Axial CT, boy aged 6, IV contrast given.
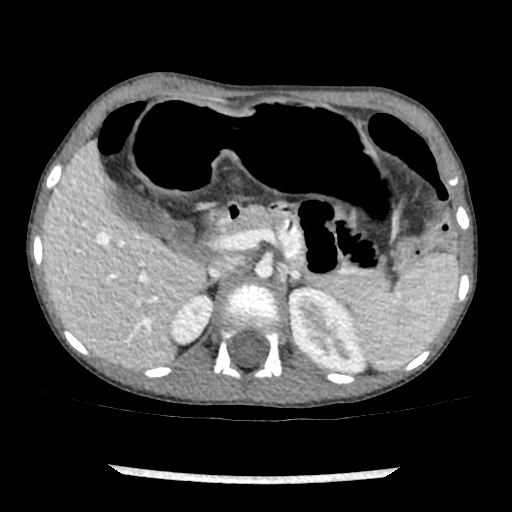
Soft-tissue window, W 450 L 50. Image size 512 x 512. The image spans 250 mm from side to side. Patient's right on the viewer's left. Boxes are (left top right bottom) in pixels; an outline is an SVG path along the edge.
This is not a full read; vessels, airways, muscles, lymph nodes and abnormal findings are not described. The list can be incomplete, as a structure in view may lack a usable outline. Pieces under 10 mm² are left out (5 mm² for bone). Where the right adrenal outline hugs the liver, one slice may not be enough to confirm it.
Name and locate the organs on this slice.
The liver is at outline M93 140L101 168L114 182L105 191L107 205L130 226L159 240L177 254L199 262L205 271L199 290L173 313L167 331L176 352L172 361L162 365L126 367L102 357L67 327L48 293L43 263V230L48 205L69 161Z. Large intestine at outline M140 98L147 100L148 104L135 120L124 150L116 157L110 159L104 157L100 152L97 141V131L101 121L117 106L130 100Z; outline M378 111L400 117L419 131L431 145L449 189V208L458 240L456 253L444 249L430 251L401 274L396 270L398 241L404 235L418 236L423 232L432 216V197L425 184L371 144L366 134L365 121L369 114Z. Gallbladder at outline M113 187L120 188L146 200L177 220L189 222L194 229L192 242L186 246H176L136 228L108 203L106 198L107 192Z. Stomach at outline M162 97L186 98L227 108H239L261 98L287 97L322 102L343 110L355 120L395 186L396 202L390 223L384 229L373 230L357 211L331 199L268 191L226 155L218 159L215 180L204 191L178 196L151 189L136 175L130 162L129 145L132 132L144 111Z. Right kidney: (170 296 212 343). Right adrenal gland at (200 278 216 291). Duodenum: (201 201 242 227). Pancreas at outline M249 205L263 206L267 211L269 224L262 227L247 228L232 233H228L229 225L239 220L243 215L246 206Z; outline M377 272H383L385 274L388 282L387 290L379 297L355 310L351 309L326 291L314 287L308 281L309 278L320 280L334 274L366 276Z. Spinal canal: (230 331 267 366). Small intestine: outline M309 198L327 200L342 210L379 248L386 260L384 268L369 274L335 271L323 277H309L295 269L282 253L269 206L272 202H296Z. Left kidney at outline M302 287L323 292L349 312L366 362L363 371L346 373L324 367L313 361L296 345L290 324L289 295L292 290Z. Spleen at outline M436 253L454 255L458 266L453 301L445 320L432 339L412 358L390 370L374 368L366 358L358 336L357 315L386 295L418 261Z. Bones at (33 237 42 263); (46 166 61 187); (65 331 87 354); (145 367 170 377); (214 343 239 377); (227 285 277 325); outline M272 333H275L277 335V353L281 371L278 375H274L273 373L270 376L260 377L256 374L264 368V364L269 355L271 347L270 341L266 335Z; (328 373 353 383); (406 351 428 370); (449 178 457 185); (456 207 468 228); (458 275 469 299). The skin surface is at outline M152 72H175L255 86H377L401 93L431 113L447 136L465 174L475 217L477 270L471 301L459 326L427 368L398 387L352 403L310 409L184 405L120 389L92 373L65 349L42 311L28 267L27 231L36 189L49 159L81 114L113 86Z.